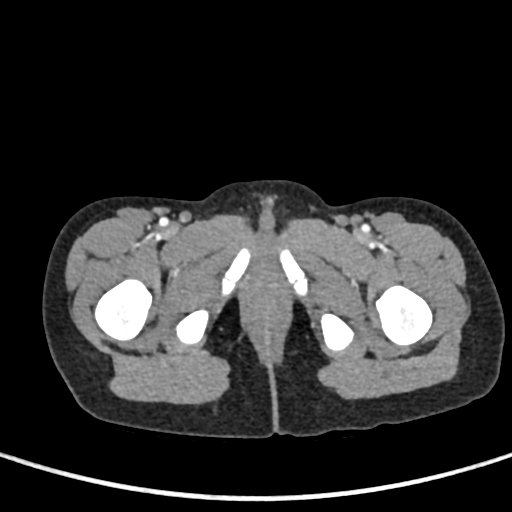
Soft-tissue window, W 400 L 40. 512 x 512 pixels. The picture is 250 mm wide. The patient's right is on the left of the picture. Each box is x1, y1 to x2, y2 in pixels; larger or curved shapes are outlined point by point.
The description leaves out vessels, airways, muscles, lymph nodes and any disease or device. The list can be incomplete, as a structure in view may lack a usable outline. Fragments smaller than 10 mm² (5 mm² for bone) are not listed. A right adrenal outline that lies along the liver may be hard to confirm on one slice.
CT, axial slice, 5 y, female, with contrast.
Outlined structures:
| Structure | Location |
|---|---|
| Right proximal femur | x1=95 y1=280 x2=151 y2=340 |
| Rectum | x1=260 y1=298 x2=270 y2=343 |
| Left proximal femur | x1=376 y1=286 x2=431 y2=344 |
| Other bones | x1=176 y1=310 x2=207 y2=343; outline [244, 248, 249, 253, 247, 265, 243, 273, 234, 283, 233, 288, 228, 293, 225, 294, 223, 293, 222, 289, 222, 281, 234, 259, 239, 252]; outline [284, 250, 287, 250, 290, 253, 303, 272, 307, 288, 304, 294, 300, 294, 296, 291, 294, 284, 288, 279, 286, 275, 280, 259, 280, 255]; x1=321 y1=314 x2=353 y2=350 |
| Outer skin contour | outline [250, 180, 296, 182, 335, 203, 374, 197, 415, 198, 451, 214, 477, 246, 503, 309, 505, 344, 499, 373, 491, 388, 471, 403, 430, 417, 310, 437, 221, 439, 174, 435, 116, 425, 88, 413, 58, 373, 43, 326, 44, 277, 50, 252, 63, 226, 80, 209, 105, 198, 156, 196, 194, 199, 228, 184] |